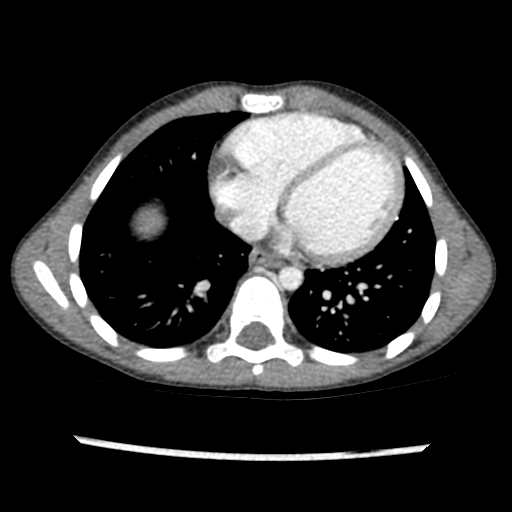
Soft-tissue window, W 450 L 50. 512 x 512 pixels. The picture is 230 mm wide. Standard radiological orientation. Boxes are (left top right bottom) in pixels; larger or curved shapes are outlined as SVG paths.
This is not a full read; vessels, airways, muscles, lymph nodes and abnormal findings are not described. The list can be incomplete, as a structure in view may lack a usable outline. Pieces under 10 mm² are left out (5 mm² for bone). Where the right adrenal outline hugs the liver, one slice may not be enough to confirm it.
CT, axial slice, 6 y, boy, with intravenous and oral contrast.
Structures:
Right lung: outline M233 111L244 112L247 116L214 144L207 165V192L216 221L250 247L247 268L238 278L218 320L200 337L165 347L129 339L100 314L82 281L80 249L86 219L121 162L162 126L183 117Z with a hole M154 198L166 209L167 227L155 240L138 241L129 230L130 216L140 204Z with a hole M202 279H207L210 287L202 297L193 296L194 286Z; area 51.8 cm²
Liver: (133 206 165 236); area 1.7 cm²
Heart: outline M282 112L322 114L359 126L379 139L400 166L403 190L392 223L370 249L350 261L331 266L318 265L259 247L238 235L216 208L210 192L209 168L221 141L249 120Z; area 47.0 cm²
Vertebral canal: (241 323 270 350)
Esophagus: (251 250 278 268)
Left lung: outline M407 173L423 200L435 237L433 275L418 317L405 331L375 349L343 352L310 341L299 332L290 317L288 303L291 296L303 283L307 270L323 271L345 266L370 252L381 241L398 219Z; area 26.9 cm²
Bone: outline M37 261L42 262L51 272L57 285L67 300V307L64 308L61 306L46 290L38 279L36 272L34 270V264Z; (68 224 81 261); (69 274 86 306); outline M118 155L120 158L113 172L99 194L94 199H92L90 195L94 182L104 168Z; (90 315 117 345); (137 348 184 362); outline M250 278L266 279L277 292L283 310L281 336L287 344L301 351L302 359L297 365L293 366L282 358L274 357L262 361L261 372L255 374L252 370L256 364L236 355H227L215 362L209 359L208 349L211 346L223 344L230 337L233 304L240 287Z with a hole M256 320L270 329L276 342L266 348L253 351L238 345L235 337L246 324Z; (242 94 282 112); (311 347 355 365); (386 332 413 358); (406 157 432 206); (422 292 439 322); (437 239 447 275)
Body surface (skin): outline M298 80L343 86L372 100L394 116L420 142L485 237L495 263L493 286L480 310L455 337L423 359L361 385L301 393L224 391L161 385L128 376L66 346L29 315L12 284L11 264L15 250L28 230L65 192L120 126L156 100L195 84L211 81L269 84Z